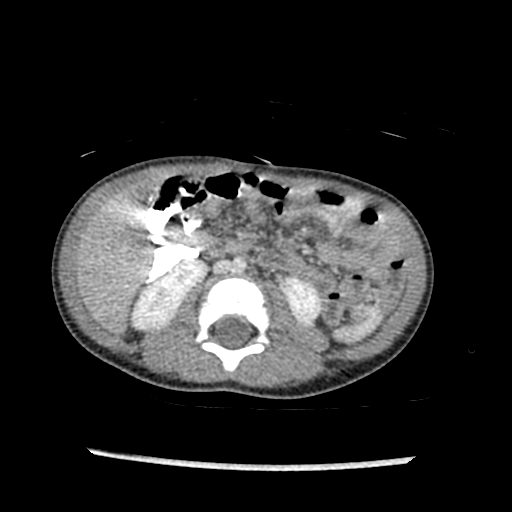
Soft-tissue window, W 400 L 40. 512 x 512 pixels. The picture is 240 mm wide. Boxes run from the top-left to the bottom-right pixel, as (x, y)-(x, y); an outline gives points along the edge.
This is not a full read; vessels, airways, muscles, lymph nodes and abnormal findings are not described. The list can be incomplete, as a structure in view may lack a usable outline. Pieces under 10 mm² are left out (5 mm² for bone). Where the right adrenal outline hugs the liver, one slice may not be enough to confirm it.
Pediatric CT, axial slice, 2 y, male, with intravenous and oral contrast.
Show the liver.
Outline (156, 176) (159, 179) (145, 205) (145, 223) (154, 260) (131, 304) (125, 330) (117, 335) (99, 325) (86, 309) (76, 280) (76, 253) (90, 218) (110, 195).
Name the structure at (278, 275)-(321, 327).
Left kidney.
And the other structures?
- Right kidney: outline (183, 259) (198, 259) (205, 262) (208, 271) (204, 280) (185, 298) (167, 325) (151, 330) (141, 330) (134, 327) (130, 317) (140, 293) (150, 282) (162, 276)
- Bones: outline (227, 278) (240, 278) (257, 287) (262, 295) (263, 302) (261, 305) (265, 309) (267, 326) (261, 331) (245, 315) (225, 313) (205, 328) (207, 337) (197, 341) (198, 335) (202, 330) (199, 317) (203, 304) (207, 301) (212, 287); outline (206, 342) (212, 342) (227, 350) (238, 350) (252, 344) (260, 343) (263, 346) (263, 349) (259, 353) (252, 353) (244, 356) (233, 370) (229, 370) (224, 368) (223, 362) (217, 355) (211, 351) (205, 350) (202, 347) (202, 344)
- Skin surface: outline (186, 155) (326, 170) (369, 183) (399, 200) (423, 230) (433, 262) (433, 284) (427, 309) (405, 347) (389, 362) (363, 378) (304, 399) (266, 399) (227, 392) (165, 389) (128, 375) (84, 348) (65, 325) (52, 286) (54, 245) (67, 214) (92, 185) (116, 170) (153, 158)